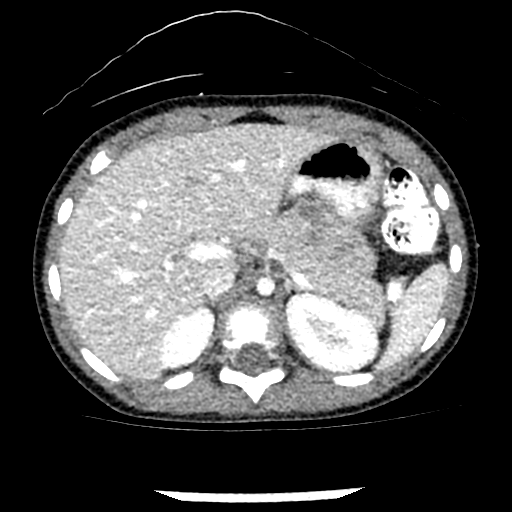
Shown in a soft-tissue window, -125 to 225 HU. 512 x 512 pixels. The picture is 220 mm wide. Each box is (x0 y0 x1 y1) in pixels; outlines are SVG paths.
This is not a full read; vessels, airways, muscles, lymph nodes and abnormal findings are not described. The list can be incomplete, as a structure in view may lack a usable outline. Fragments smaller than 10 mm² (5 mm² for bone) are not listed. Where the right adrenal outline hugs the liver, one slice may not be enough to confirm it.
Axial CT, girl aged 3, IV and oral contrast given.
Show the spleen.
Outline M436 261L443 262L447 269L448 286L434 323L419 344L403 359L388 369L375 371L374 367L390 337L396 308L417 276Z; 6.9 cm².
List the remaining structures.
Liver: outline M234 123L279 124L337 137L309 148L292 165L263 241L239 244L236 275L231 285L212 299L183 311L167 325L157 348V360L164 373L154 379L118 373L81 340L63 302L59 251L76 203L110 164L136 146L157 138Z; 71.1 cm²
Right kidney: (159 305 214 370); 4.6 cm²
Pancreas: outline M285 211L293 212L304 223L308 230L311 249L320 260L358 280H372L380 284L385 300V320L381 329H378L359 309L319 293L302 273L288 266L281 250L268 243L267 233L270 226L275 218Z; 8.3 cm²
Stomach: outline M338 139L352 140L369 147L384 163L381 192L364 233L314 197L285 196L300 160L315 148Z; 10.9 cm²
Left adrenal gland: (285 278 301 295)
Left kidney: outline M299 294L323 297L366 317L377 334V356L366 365L345 372L325 369L309 359L295 342L286 321V302Z; 9.9 cm²
Small intestine: outline M298 198L317 200L350 228L369 240L379 261L371 278L362 279L352 275L316 254L308 225L289 207Z; 6.6 cm²
Large intestine: outline M395 164L407 168L416 175L439 213L441 234L435 252L431 256L397 254L380 232L379 226L385 215L380 203L382 189L389 168Z; outline M400 275L414 277L397 303L392 314L390 325L386 300V284L392 277Z; 9.2 cm²
Bones: (48 267 60 297); (58 200 72 222); (83 350 116 380); (91 152 109 173); (166 372 192 388); outline M224 369L240 372L251 377L258 376L260 374L274 369H278L282 372V377L278 381L270 384L263 391L259 398L254 400L240 386L232 383H227L221 379L220 374Z; (225 308 270 347); (336 374 370 385); (423 320 443 348); (434 186 448 208); (450 247 461 270)
Skin surface: outline M292 92L343 96L386 110L416 129L446 161L467 201L478 249L475 294L458 340L436 369L414 389L380 407L343 418L242 424L175 423L135 418L111 409L82 386L61 363L47 339L38 313L32 271L34 243L42 208L52 186L71 156L90 135L120 116L152 102L199 93Z